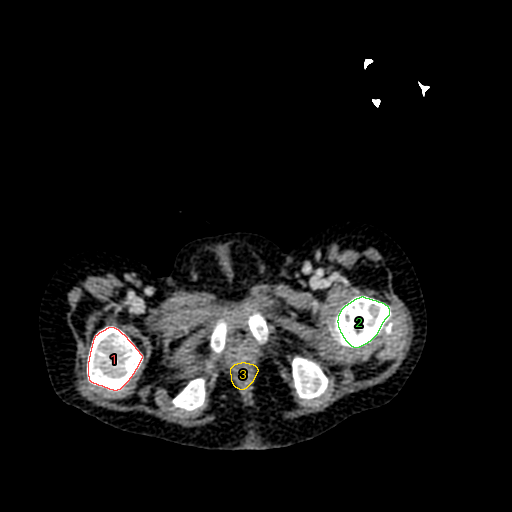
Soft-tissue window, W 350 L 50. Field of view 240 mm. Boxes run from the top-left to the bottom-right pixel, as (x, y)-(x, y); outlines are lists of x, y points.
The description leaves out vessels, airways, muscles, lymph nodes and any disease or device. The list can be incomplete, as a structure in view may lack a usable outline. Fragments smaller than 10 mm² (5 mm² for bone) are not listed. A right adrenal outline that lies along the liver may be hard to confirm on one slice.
CT, axial slice, male, 4 years old, with intravenous and oral contrast.
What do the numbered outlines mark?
1: right proximal femur
2: left proximal femur
3: rectum
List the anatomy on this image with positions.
Right proximal femur: (88, 327)-(142, 390); 5.5 cm²
Rectum: (230, 362)-(258, 389); 1.3 cm²
Left proximal femur: (337, 296)-(389, 347); 4.1 cm²
Other bones: (173, 379)-(204, 410); (211, 323)-(226, 351); (248, 314)-(267, 339); (292, 358)-(327, 398); (334, 326)-(347, 345)
Skin surface: outline (345, 221) (374, 226) (398, 244) (415, 271) (425, 303) (426, 336) (419, 359) (401, 389) (382, 405) (293, 445) (261, 450) (214, 450) (114, 428) (68, 404) (55, 391) (40, 342) (39, 309) (48, 282) (69, 258) (87, 251) (105, 251) (161, 271) (186, 245) (210, 234) (247, 232) (282, 245) (292, 245) (323, 228)